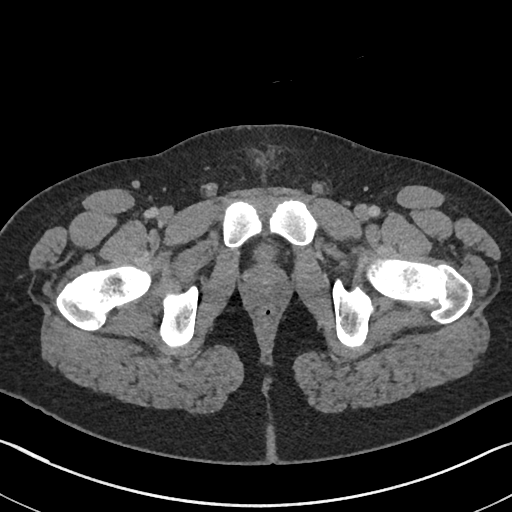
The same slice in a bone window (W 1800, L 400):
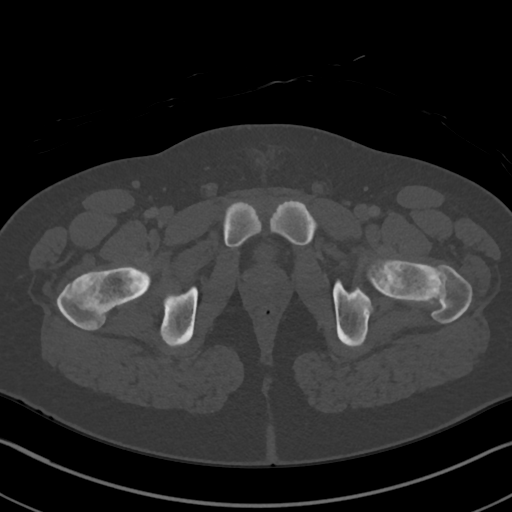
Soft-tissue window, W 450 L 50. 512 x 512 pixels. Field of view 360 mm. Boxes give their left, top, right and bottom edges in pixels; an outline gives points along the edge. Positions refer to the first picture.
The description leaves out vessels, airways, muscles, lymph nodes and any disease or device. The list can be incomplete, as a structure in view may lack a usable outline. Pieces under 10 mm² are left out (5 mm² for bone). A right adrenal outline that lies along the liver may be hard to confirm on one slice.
Axial CT image, 13 y, boy, with contrast.
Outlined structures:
- Urinary bladder: left=252, top=242, right=280, bottom=265
- Rectum: left=253, top=305, right=279, bottom=326
- Prostate: left=244, top=267, right=289, bottom=304
- Right proximal femur: outline (121, 265) (136, 266) (153, 273) (150, 287) (143, 296) (111, 309) (106, 314) (104, 325) (95, 331) (80, 329) (63, 317) (55, 301) (68, 282) (87, 271)
- Left proximal femur: outline (378, 258) (402, 258) (427, 264) (443, 263) (452, 267) (472, 285) (473, 296) (468, 309) (451, 323) (442, 324) (430, 317) (430, 310) (434, 307) (431, 302) (398, 300) (382, 295) (373, 287) (364, 272) (365, 265)
- Other bones: left=160, top=287, right=197, bottom=346; left=224, top=202, right=261, bottom=247; left=270, top=200, right=316, bottom=245; left=332, top=281, right=372, bottom=346
- Skin surface: outline (247, 124) (315, 128) (373, 150) (420, 160) (477, 184) (510, 208) (509, 398) (445, 429) (381, 451) (304, 465) (235, 467) (178, 461) (118, 447) (80, 433) (0, 393) (1, 226) (32, 197) (75, 174) (117, 160) (157, 154) (203, 132)